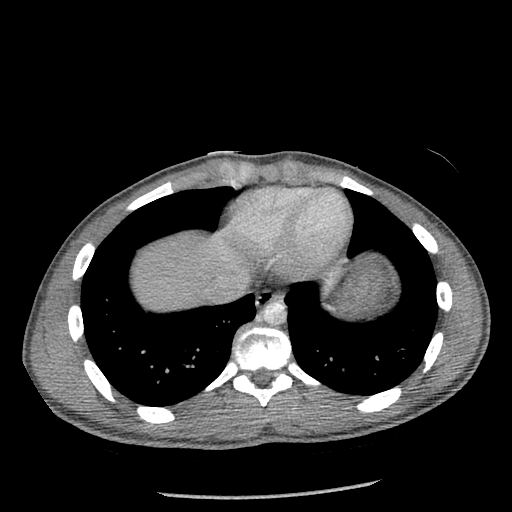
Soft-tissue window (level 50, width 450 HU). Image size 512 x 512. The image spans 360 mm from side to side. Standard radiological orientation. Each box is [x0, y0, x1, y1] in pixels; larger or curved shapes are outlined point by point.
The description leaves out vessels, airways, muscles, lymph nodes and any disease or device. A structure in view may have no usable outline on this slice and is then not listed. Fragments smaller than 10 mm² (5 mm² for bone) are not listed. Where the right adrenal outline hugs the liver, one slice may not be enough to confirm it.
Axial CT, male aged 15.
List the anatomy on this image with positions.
Right lung: outline 222,186 232,191 221,206 215,228 186,227 137,247 127,267 127,289 145,314 164,316 222,306 249,294 253,296 255,314 237,327 225,365 202,389 168,405 139,403 108,380 90,350 82,316 84,275 98,247 139,208 185,190 with a hole 183,363 193,363 196,367 185,368
Liver: outline 189,230 222,234 253,265 255,274 251,285 240,297 222,303 169,312 143,308 129,286 133,257 139,249 152,242
Heart: outline 302,185 328,186 343,193 352,212 351,233 340,254 317,272 296,279 280,279 259,268 233,241 225,216 232,201 246,190
Spinal canal: [251, 369, 272, 384]
Esophagus: [256, 287, 275, 308]
Left lung: outline 347,190 376,200 402,222 427,253 435,277 437,312 421,360 405,378 375,393 339,391 307,373 294,355 288,328 289,307 285,299 290,292 309,284 316,288 318,307 345,324 375,322 393,312 400,303 404,290 402,277 388,255 375,247 353,255 348,253 354,230 354,210
Stomach: [332, 261, 389, 314]
Bones: [68, 306, 83, 339]; outline 87,244 93,248 93,254 84,272 80,276 74,278 72,276 74,262 80,250; outline 87,360 92,362 105,377 109,384 112,397 111,400 105,397 96,388 89,378 84,368 84,363; outline 167,183 171,185 171,192 136,208 133,209 129,206 134,200 140,196; [138, 406, 173, 423]; outline 255,328 272,328 282,332 286,336 290,345 290,352 285,363 277,369 269,369 264,366 256,369 243,369 239,366 232,377 220,385 208,389 209,385 230,363 238,364 237,354 239,352 242,353 247,351 255,343 261,342 265,345 269,340 273,339 265,334 253,333 252,331; outline 281,374 285,374 288,376 291,379 291,384 287,388 277,391 273,394 264,405 262,405 255,396 240,391 234,386 235,377 245,376 256,388 269,389 274,381; outline 291,364 297,366 305,374 317,382 315,384 305,383 289,370 288,367; outline 344,177 348,177 364,186 370,192 364,193 342,186 340,183; outline 393,388 397,388 399,390 399,396 394,402 388,406 378,411 362,411 358,408 359,404 371,396; outline 417,224 426,230 433,237 437,245 437,249 435,251 428,250 414,234 413,228; outline 437,334 440,334 442,336 441,347 433,363 429,368 426,369 426,361 424,357 425,353 432,339; [436, 282, 451, 309]
Skin surface: outline 220,150 244,154 297,151 333,158 400,189 437,216 473,259 489,304 487,346 467,382 438,406 405,423 361,437 323,443 264,443 235,449 146,447 103,439 58,416 34,383 22,353 24,333 36,292 57,251 77,225 108,198 164,168